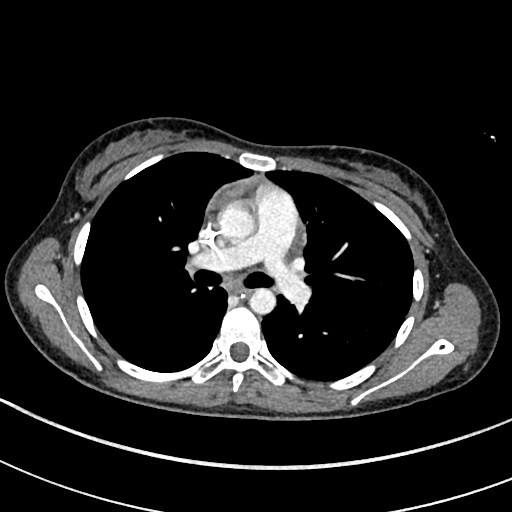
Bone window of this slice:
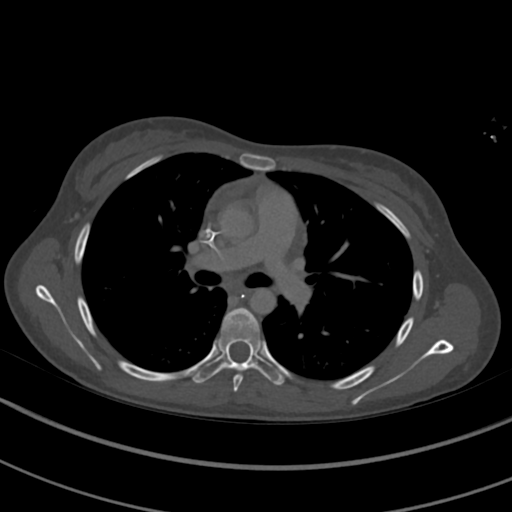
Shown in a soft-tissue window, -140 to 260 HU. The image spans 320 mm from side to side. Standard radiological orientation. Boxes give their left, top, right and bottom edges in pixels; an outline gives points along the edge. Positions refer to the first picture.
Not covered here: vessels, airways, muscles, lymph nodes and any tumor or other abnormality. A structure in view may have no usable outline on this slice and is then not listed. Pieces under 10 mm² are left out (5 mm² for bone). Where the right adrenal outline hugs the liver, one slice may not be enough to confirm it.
Pediatric CT, axial slice, female aged 16, with contrast.
Anatomy:
Spinal canal: left=230, top=342, right=249, bottom=361
Right lung: outline (186, 152) (214, 154) (243, 169) (241, 177) (221, 184) (211, 194) (197, 234) (187, 243) (184, 255) (183, 269) (193, 282) (196, 281) (194, 275) (200, 270) (214, 272) (220, 278) (217, 285) (225, 291) (227, 305) (205, 356) (184, 369) (154, 371) (127, 359) (98, 328) (82, 286) (82, 260) (92, 222) (108, 197) (123, 182) (143, 170) with a hole (173, 245) (179, 245) (182, 249) (179, 252) (171, 252) (169, 250)
Left lung: left=258, top=274, right=271, bottom=285; outline (276, 170) (316, 174) (354, 192) (401, 233) (411, 253) (411, 301) (396, 333) (378, 355) (337, 379) (312, 379) (291, 371) (270, 352) (262, 330) (262, 321) (277, 306) (280, 296) (300, 316) (314, 290) (305, 281) (310, 275) (305, 269) (304, 256) (308, 222) (302, 219) (293, 196) (268, 176) with a hole (345, 241) (348, 246) (332, 261) (331, 257) with a hole (334, 271) (359, 275) (365, 281) (339, 278) (333, 275)
Heart: outline (258, 179) (272, 182) (291, 198) (304, 229) (304, 242) (299, 253) (287, 270) (277, 276) (271, 275) (260, 261) (229, 272) (209, 268) (197, 247) (198, 233) (205, 217) (224, 193)
Esophagus: left=235, top=289, right=250, bottom=304
Right breast: outline (147, 127) (173, 130) (185, 134) (189, 138) (180, 141) (159, 143) (126, 155) (110, 163) (98, 172) (92, 178) (88, 190) (83, 195) (77, 192) (75, 184) (76, 173) (90, 156) (108, 142) (129, 132)
Left breast: outline (319, 154) (356, 156) (382, 164) (402, 173) (413, 181) (430, 201) (437, 217) (439, 229) (436, 230) (429, 226) (415, 207) (397, 193) (357, 173) (321, 161) (316, 158)
Skeleton: outline (38, 284) (41, 284) (47, 288) (58, 305) (70, 329) (75, 336) (81, 341) (86, 350) (97, 361) (101, 369) (99, 370) (95, 366) (87, 354) (70, 335) (57, 309) (52, 304) (39, 298) (36, 295) (35, 287); outline (87, 223) (89, 224) (89, 231) (85, 247) (80, 261) (76, 263) (74, 259) (75, 243) (81, 229); outline (79, 296) (84, 300) (89, 310) (93, 328) (96, 334) (94, 336) (89, 332) (81, 318) (77, 307) (77, 299); outline (234, 308) (243, 308) (257, 320) (259, 339) (265, 342) (270, 355) (291, 375) (291, 378) (285, 376) (283, 382) (276, 385) (258, 370) (248, 368) (240, 372) (243, 378) (234, 391) (232, 380) (239, 372) (232, 368) (223, 368) (201, 383) (196, 383) (191, 375) (154, 382) (130, 375) (118, 364) (118, 361) (122, 360) (151, 372) (168, 374) (182, 372) (200, 362) (210, 352) (214, 342) (221, 336) (224, 317) with a hole (236, 341) (243, 341) (249, 346) (249, 355) (241, 363) (235, 362) (229, 354) (230, 345); outline (160, 155) (161, 158) (159, 160) (144, 167) (133, 175) (126, 178) (126, 176) (135, 167) (146, 160); left=240, top=153, right=275, bottom=171; outline (371, 365) (374, 367) (371, 374) (356, 385) (345, 389) (336, 389) (331, 386) (333, 383) (346, 378); outline (439, 339) (447, 340) (453, 345) (454, 348) (447, 354) (432, 354) (425, 357) (397, 379) (378, 387) (366, 394) (357, 403) (352, 404) (352, 400) (360, 394) (382, 384) (405, 371); outline (375, 203) (379, 203) (391, 210) (406, 227) (410, 236) (408, 238) (406, 237) (376, 207); outline (410, 317) (413, 318) (412, 327) (403, 342) (396, 346) (395, 344) (398, 331) (402, 324); left=413, top=270, right=423, bottom=300
Outer skin contour: outline (158, 116) (196, 120) (251, 142) (279, 147) (335, 144) (364, 148) (394, 158) (416, 172) (439, 199) (455, 238) (489, 285) (497, 303) (499, 333) (481, 370) (452, 391) (390, 413) (347, 421) (288, 423) (227, 416) (190, 417) (146, 409) (101, 395) (59, 369) (22, 330) (2, 289) (2, 276) (16, 251) (51, 208) (78, 155) (99, 136) (117, 126)